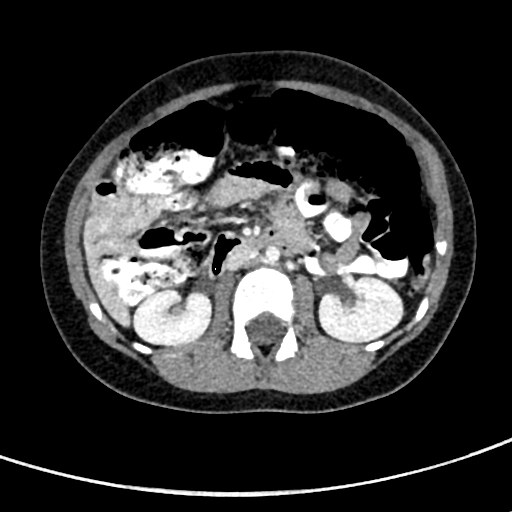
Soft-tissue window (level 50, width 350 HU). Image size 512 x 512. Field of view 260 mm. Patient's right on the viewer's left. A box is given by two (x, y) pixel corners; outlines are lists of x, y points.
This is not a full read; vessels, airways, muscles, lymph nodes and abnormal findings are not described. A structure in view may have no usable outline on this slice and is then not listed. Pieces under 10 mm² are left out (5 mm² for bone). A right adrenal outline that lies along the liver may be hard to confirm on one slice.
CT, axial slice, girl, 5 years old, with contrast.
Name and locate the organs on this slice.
[{"structure": "liver", "location": ["outline (87, 225) (90, 227) (89, 234) (99, 273) (107, 286) (127, 309) (128, 324) (126, 327) (121, 325) (108, 312) (95, 289) (85, 252) (84, 229)"]},
{"structure": "small intestine", "location": ["outline (103, 178) (108, 178) (124, 192) (159, 212) (161, 215) (154, 221) (156, 224) (208, 230) (212, 235) (211, 239) (207, 244) (186, 243) (166, 256) (135, 252) (99, 253) (87, 212) (91, 185)", "outline (253, 153) (270, 154) (300, 174) (343, 184) (381, 203) (385, 209) (387, 230) (407, 260) (404, 276) (398, 279) (365, 273) (308, 272) (300, 255) (287, 255) (280, 250) (280, 233) (267, 216) (275, 191) (224, 208) (206, 204) (203, 193) (213, 177)"]},
{"structure": "large intestine", "location": ["outline (191, 245) (200, 245) (205, 250) (205, 263) (201, 272) (186, 285) (160, 287) (133, 305) (128, 305) (117, 294) (105, 279) (99, 265) (99, 258) (102, 256) (141, 255) (151, 258) (169, 258)", "outline (201, 98) (211, 100) (219, 107) (226, 145) (219, 166) (200, 188) (195, 205) (183, 212) (161, 210) (119, 185) (112, 177) (112, 167) (127, 139) (150, 122)", "outline (279, 87) (307, 90) (363, 107) (395, 123) (410, 139) (421, 164) (423, 195) (431, 212) (434, 234) (431, 268) (425, 285) (416, 296) (409, 298) (406, 295) (412, 269) (402, 246) (390, 231) (387, 206) (341, 181) (303, 173) (272, 149) (279, 132) (273, 91)"]},
{"structure": "right kidney", "location": ["outline (169, 289) (175, 290) (181, 296) (181, 299) (170, 308) (174, 314) (182, 311) (184, 300) (191, 292) (205, 295) (211, 303) (212, 314) (208, 326) (196, 340) (190, 343) (171, 346) (154, 344) (140, 338) (134, 330) (133, 313) (137, 306) (148, 296)"]},
{"structure": "duodenum", "location": ["outline (223, 230) (229, 230) (245, 237) (254, 237) (267, 230) (273, 230) (277, 234) (277, 242) (275, 244) (269, 244) (263, 247) (243, 248) (236, 251) (228, 259) (223, 273) (219, 277) (212, 279) (208, 276) (210, 254) (216, 236)"]},
{"structure": "stomach", "location": ["outline (253, 92) (263, 92) (270, 97) (275, 115) (276, 129) (273, 139) (268, 144) (259, 149) (250, 150) (238, 147) (230, 141) (225, 130) (225, 113) (231, 101)"]},
{"structure": "spinal canal", "location": ["outline (263, 312) (267, 312) (277, 317) (282, 322) (285, 329) (280, 340) (272, 345) (259, 345) (253, 342) (247, 334) (248, 323) (254, 317)"]},
{"structure": "left kidney", "location": ["outline (363, 276) (375, 278) (390, 286) (403, 303) (403, 315) (392, 329) (374, 339) (361, 342) (337, 339) (327, 333) (320, 324) (320, 301) (325, 294) (333, 292) (343, 301) (352, 303) (356, 299) (353, 284) (357, 278)"]},
{"structure": "bones", "location": ["(92, 305)-(100, 316)", "(135, 344)-(149, 351)", "outline (261, 268) (275, 270) (289, 281) (292, 291) (292, 313) (289, 318) (283, 319) (270, 311) (262, 311) (249, 319) (244, 326) (244, 330) (251, 355) (240, 357) (232, 349) (236, 291) (246, 275)", "(277, 331)-(296, 359)", "(369, 342)-(379, 349)", "(418, 302)-(427, 316)", "(438, 243)-(445, 251)"]},
{"structure": "skin surface", "location": ["outline (276, 49) (326, 54) (366, 70) (401, 94) (435, 129) (455, 159) (473, 204) (475, 266) (467, 297) (449, 334) (426, 367) (403, 387) (373, 401) (322, 413) (198, 413) (126, 397) (104, 385) (75, 359) (50, 315) (40, 271) (40, 235) (48, 199) (65, 168) (94, 131) (126, 98) (151, 79) (205, 56)"]}]